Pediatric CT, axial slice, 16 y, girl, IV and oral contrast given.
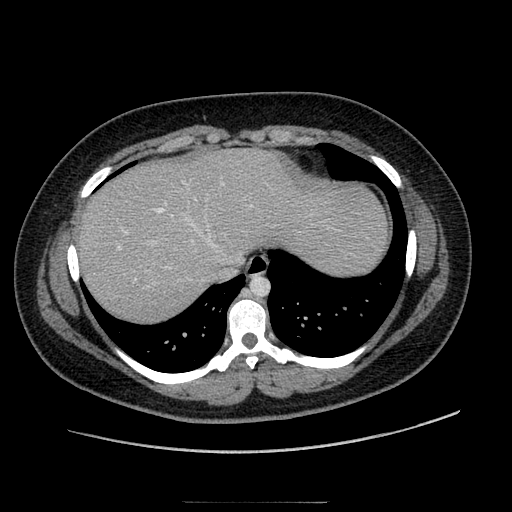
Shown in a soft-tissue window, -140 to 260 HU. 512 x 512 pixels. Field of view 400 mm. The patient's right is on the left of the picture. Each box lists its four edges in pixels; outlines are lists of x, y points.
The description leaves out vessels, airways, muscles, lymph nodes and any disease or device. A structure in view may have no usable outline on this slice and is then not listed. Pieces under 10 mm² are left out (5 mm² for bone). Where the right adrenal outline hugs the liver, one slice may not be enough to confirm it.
Outlined structures:
[{"structure": "liver", "location": ["outline (240, 147) (276, 155) (305, 188) (332, 190) (351, 185) (368, 188) (383, 207) (388, 221) (387, 243) (375, 265) (361, 275) (340, 277) (320, 271) (280, 247) (259, 245) (173, 317) (154, 323) (135, 323) (108, 312) (89, 290) (79, 258) (80, 220) (90, 199) (108, 182) (132, 168)"]},
{"structure": "right lung", "location": ["outline (240, 275) (243, 276) (243, 284) (225, 310) (225, 332) (221, 344) (203, 364) (187, 371) (159, 371) (135, 359) (105, 331) (86, 299) (89, 295) (103, 311) (122, 322) (155, 326) (180, 315) (209, 288)"]},
{"structure": "vertebral canal", "location": ["left=242, top=333, right=256, bottom=347"]},
{"structure": "esophagus", "location": ["left=245, top=254, right=267, bottom=277"]},
{"structure": "left lung", "location": ["outline (321, 144) (332, 144) (361, 158) (389, 179) (397, 191) (407, 231) (403, 278) (390, 310) (362, 343) (346, 353) (331, 357) (303, 353) (275, 333) (268, 309) (272, 289) (268, 277) (272, 261) (270, 255) (283, 252) (335, 280) (363, 278) (387, 256) (394, 237) (394, 217) (385, 192) (374, 181) (333, 177) (319, 147)"]},
{"structure": "heart", "location": ["left=294, top=152, right=316, bottom=174"]},
{"structure": "bone", "location": ["left=67, top=246, right=78, bottom=279", "outline (104, 168) (109, 168) (109, 171) (106, 176) (94, 187) (89, 194) (83, 196) (81, 193) (86, 183) (94, 174)", "outline (241, 300) (251, 300) (263, 309) (265, 312) (263, 336) (273, 346) (280, 350) (287, 349) (296, 357) (336, 358) (362, 350) (349, 363) (337, 368) (305, 366) (290, 359) (283, 363) (261, 350) (240, 352) (222, 371) (214, 368) (198, 378) (175, 384) (160, 383) (145, 376) (119, 354) (121, 352) (142, 366) (165, 374) (204, 369) (214, 357) (222, 356) (232, 344) (229, 314) (232, 307) with a hole (248, 332) (258, 338) (258, 342) (251, 350) (241, 342) (242, 336)", "left=246, top=356, right=257, bottom=368", "outline (372, 156) (385, 161) (395, 170) (399, 176) (399, 185) (396, 185) (390, 179) (377, 165)", "left=406, top=231, right=416, bottom=274"]},
{"structure": "body surface (skin)", "location": ["outline (242, 92) (319, 92) (348, 98) (392, 119) (428, 150) (461, 199) (471, 237) (469, 286) (451, 334) (430, 362) (402, 383) (338, 409) (279, 421) (236, 425) (174, 421) (123, 407) (71, 384) (55, 373) (32, 345) (20, 319) (14, 293) (14, 255) (18, 236) (42, 184) (77, 142) (120, 114) (168, 100)"]}]